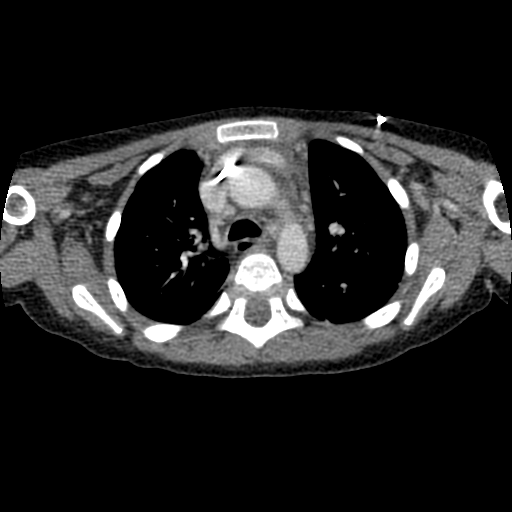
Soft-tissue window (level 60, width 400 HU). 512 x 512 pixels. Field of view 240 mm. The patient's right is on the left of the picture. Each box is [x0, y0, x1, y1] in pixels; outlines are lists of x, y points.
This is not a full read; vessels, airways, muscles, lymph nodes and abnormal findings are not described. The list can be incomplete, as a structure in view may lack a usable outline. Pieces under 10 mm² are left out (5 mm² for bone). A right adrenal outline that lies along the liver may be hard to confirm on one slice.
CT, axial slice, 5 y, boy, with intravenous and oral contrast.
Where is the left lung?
Outline 314,140 331,142 360,156 389,191 405,224 403,270 396,289 380,307 353,321 333,322 316,317 305,307 295,287 295,277 308,265 316,248 308,169 308,149 with a hole 333,221 344,229 341,234 333,236 329,233 327,227.
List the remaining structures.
Right lung: outline 181,151 192,152 199,164 196,189 205,219 194,225 196,218 189,215 185,225 181,226 187,235 185,247 177,258 178,266 163,284 180,273 183,275 190,262 198,257 200,268 208,262 224,260 227,272 206,309 195,312 188,321 181,320 185,317 165,321 143,313 126,295 116,267 116,237 126,206 141,179
Esophagus: [231, 238, 266, 259]
Spinal canal: [244, 298, 270, 326]
Bones: [3, 185, 35, 225]; outline 77,285 84,286 105,313 121,328 121,331 119,333 117,333 94,312 80,307 75,302 72,296 72,289; [106, 211, 120, 240]; [108, 279, 126, 310]; [139, 154, 162, 173]; [144, 324, 179, 342]; [210, 292, 230, 315]; [217, 122, 277, 143]; outline 241,297 246,301 243,318 248,324 255,328 263,327 270,320 272,316 269,300 273,297 278,297 281,300 283,308 287,314 298,320 300,324 280,331 257,347 239,334 221,327 229,316 236,299; [235, 254, 281, 291]; [286, 289, 303, 310]; [337, 137, 361, 152]; outline 394,302 399,303 399,309 387,323 372,328 365,322 367,317 381,308; [388, 179, 408, 207]; outline 435,267 441,268 445,274 444,281 441,287 426,299 417,311 413,320 409,324 406,324 404,321 412,311 416,299 427,277; [405, 243, 418, 274]; [483, 180, 509, 233]
Skin surface: outline 240,106 363,111 448,128 477,139 493,162 510,208 510,293 441,337 373,367 341,373 249,378 179,374 102,357 47,331 1,297 1,205 16,168 27,153 79,136